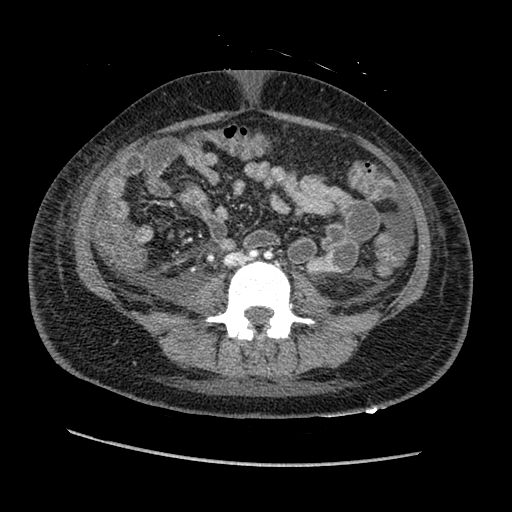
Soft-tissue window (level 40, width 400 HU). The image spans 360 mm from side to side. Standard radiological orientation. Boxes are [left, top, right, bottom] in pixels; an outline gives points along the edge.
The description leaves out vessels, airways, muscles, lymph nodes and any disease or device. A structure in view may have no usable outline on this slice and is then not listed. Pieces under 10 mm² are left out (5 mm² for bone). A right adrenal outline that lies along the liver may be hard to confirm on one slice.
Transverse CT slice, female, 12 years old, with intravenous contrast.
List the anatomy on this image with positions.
| Label | Position |
|---|---|
| Small intestine | outline 167,137 172,137 182,144 188,143 213,152 218,160 212,167 218,176 218,182 212,185 205,177 187,167 179,153 161,176 161,180 171,188 166,197 150,193 146,187 144,175 141,172 135,173 125,180 124,189 121,192 127,208 126,216 124,218 110,217 104,208 107,197 106,184 130,154 139,152 153,140; outline 197,184 204,186 207,190 210,199 210,210 212,212 218,208 221,210 225,225 225,237 230,242 229,246 227,247 222,247 211,237 207,228 206,218 204,216 199,219 196,218 185,210 180,204 180,193 184,189; [242, 231, 279, 248]; outline 262,161 279,165 287,172 294,171 299,179 319,174 327,185 336,186 352,198 375,208 379,227 360,245 351,269 312,274 305,263 296,265 290,260 288,248 293,241 309,238 315,242 315,249 320,251 326,227 341,220 338,215 309,213 296,217 273,188 265,188 246,175 246,164; 62.6 cm² |
| Large intestine | outline 101,220 118,224 144,224 152,231 146,265 140,274 130,277 121,276 114,273 101,261 92,241 94,229; [187, 122, 267, 161]; [346, 158, 392, 202]; [373, 234, 408, 277]; 35.9 cm² |
| Bones | outline 255,262 270,264 282,272 289,284 290,311 296,317 309,319 312,323 293,321 285,337 270,337 267,330 271,327 269,320 274,314 273,310 262,305 249,306 243,314 248,321 247,327 252,331 252,336 250,339 240,339 236,335 231,336 226,324 222,321 207,320 226,311 232,278 243,266 |
| Skin surface | outline 211,70 283,70 334,85 382,116 419,151 444,182 461,214 469,239 473,289 467,332 459,352 449,368 429,387 375,412 359,409 342,417 230,419 181,413 133,401 73,376 49,354 34,324 28,291 30,236 48,188 77,151 135,101 171,80 |